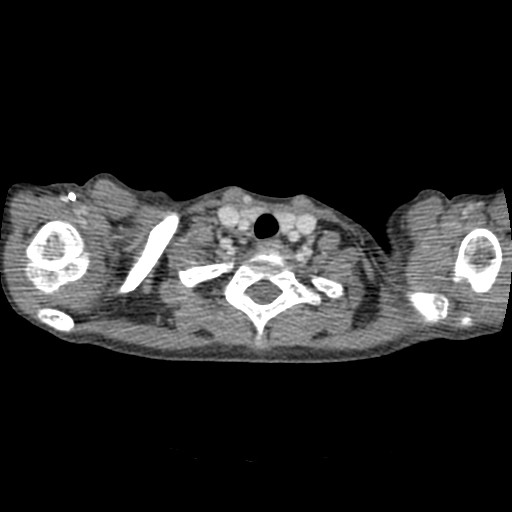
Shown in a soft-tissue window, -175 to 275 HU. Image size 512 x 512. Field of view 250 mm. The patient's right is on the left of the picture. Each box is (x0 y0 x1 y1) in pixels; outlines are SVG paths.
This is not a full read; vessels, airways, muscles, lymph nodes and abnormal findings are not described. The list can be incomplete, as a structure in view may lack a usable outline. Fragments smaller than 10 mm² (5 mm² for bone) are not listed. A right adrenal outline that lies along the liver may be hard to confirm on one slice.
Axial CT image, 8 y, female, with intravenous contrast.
Structures:
- Vertebral canal: outline M259 281L271 282L281 290L280 293L270 302L255 301L249 295L248 289Z
- Esophagus: (254 240 280 253)
- Bone: outline M52 221L64 222L75 228L83 240L84 250L89 254V263L83 275L76 281L61 285L51 292H45L36 286L31 279L34 276L26 269L28 266L26 250L36 234Z; outline M44 309H52L62 312L72 320L73 325L68 330L58 329L50 325L38 316V313Z; outline M168 215H173L177 220L176 229L169 241L145 277L132 290L122 291V286L134 265L142 255L150 232Z; outline M223 263H232V266L226 271H223L219 275L198 281L190 287L184 285L181 282V271H185L199 266Z; outline M243 265L250 267L255 273L260 272L263 274L242 293L257 304H269L283 292L270 280L268 274L275 276L285 269L292 272L296 280L307 290L318 295L320 298L319 302H300L287 307L269 318L260 332L245 312L226 299L225 293L229 283Z; (253 253 281 264); (312 278 341 297); outline M417 292L435 294L444 297L447 300L448 304L447 314L444 317H439L435 321L427 319V317L421 312L415 304V301L413 299V294Z; outline M481 228L488 230L495 236L501 250L502 260L495 280L489 289L484 292H477L466 277L463 276L459 280H456L455 263L463 239L473 230Z
- Body surface (skin): outline M99 175L112 176L137 188L182 198L225 187L274 197L306 196L375 231L398 207L422 192L492 193L502 198L510 209V303L499 325L485 335L432 340L378 357L343 362L171 361L67 341L26 320L1 293V210L11 191L21 184L80 182Z